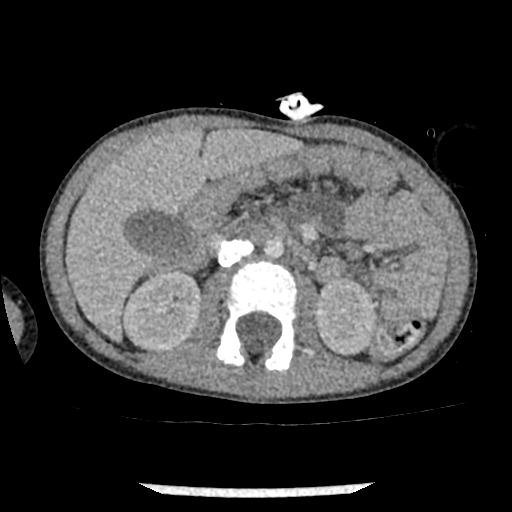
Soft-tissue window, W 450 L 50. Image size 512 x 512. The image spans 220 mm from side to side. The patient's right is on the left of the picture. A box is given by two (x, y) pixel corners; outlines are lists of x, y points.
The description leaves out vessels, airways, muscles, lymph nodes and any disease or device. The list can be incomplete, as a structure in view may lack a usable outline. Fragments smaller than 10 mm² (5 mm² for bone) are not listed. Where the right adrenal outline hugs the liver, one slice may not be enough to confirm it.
CT, axial slice, boy aged 6, IV contrast given.
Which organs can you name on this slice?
Liver, gallbladder, right kidney, large intestine, duodenum, small intestine and left kidney.
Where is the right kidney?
Outline (173, 272) (185, 274) (197, 284) (200, 304) (195, 325) (189, 335) (175, 347) (163, 350) (140, 347) (129, 338) (124, 329) (125, 308) (132, 295) (144, 283); 8.7 cm².
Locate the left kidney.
Outline (334, 280) (349, 280) (359, 284) (367, 292) (373, 305) (375, 322) (371, 338) (360, 351) (354, 354) (338, 353) (330, 349) (322, 341) (318, 332) (316, 313) (320, 291) (324, 285); 6.7 cm².
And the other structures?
Liver: outline (229, 128) (266, 131) (297, 139) (302, 144) (292, 151) (223, 177) (207, 178) (176, 211) (141, 205) (123, 216) (119, 227) (122, 240) (148, 263) (123, 301) (120, 311) (122, 340) (115, 341) (83, 312) (68, 277) (68, 232) (80, 198) (103, 167) (148, 138) (185, 129) (199, 129) (205, 136) (212, 130); 32.2 cm²
Gallbladder: outline (143, 207) (162, 209) (192, 223) (199, 237) (195, 254) (186, 261) (172, 262) (152, 259) (133, 250) (123, 239) (121, 226) (129, 212); 6.2 cm²
Large intestine: outline (316, 144) (348, 146) (379, 154) (394, 165) (397, 182) (390, 190) (360, 188) (332, 172) (321, 175) (305, 173) (278, 182) (267, 181) (237, 196) (215, 227) (207, 245) (208, 261) (201, 270) (195, 273) (171, 270) (144, 274) (151, 261) (179, 264) (195, 257) (200, 247) (200, 234) (183, 210) (205, 184); outline (401, 317) (422, 318) (426, 323) (423, 336) (415, 346) (402, 355) (388, 361) (375, 361) (370, 357) (368, 351) (376, 329) (382, 323); 17.4 cm²
Duodenum: outline (242, 221) (262, 224) (290, 236) (306, 247) (312, 253) (313, 259) (310, 261) (304, 260) (284, 242) (277, 238) (271, 238) (255, 243) (249, 237) (244, 235) (235, 235) (228, 237) (226, 235) (227, 229) (233, 224); 2.2 cm²
Small intestine: outline (365, 190) (388, 194) (406, 190) (415, 196) (439, 227) (447, 247) (447, 260) (439, 302) (431, 317) (399, 315) (383, 319) (381, 302) (384, 292) (372, 282) (375, 270) (397, 272) (402, 267) (402, 260) (418, 247) (416, 242) (381, 250) (361, 239) (331, 237) (307, 222) (296, 231) (288, 231) (272, 225) (266, 218) (268, 208) (285, 204) (297, 193) (319, 192) (347, 203); outline (323, 256) (334, 256) (342, 259) (345, 262) (351, 277) (335, 278) (322, 283) (318, 283) (316, 281) (315, 271) (318, 262); 21.6 cm²
Bones: outline (258, 262) (282, 267) (289, 273) (295, 286) (294, 317) (291, 323) (293, 348) (289, 365) (282, 370) (270, 369) (266, 365) (281, 335) (282, 325) (275, 316) (259, 309) (241, 315) (235, 322) (243, 361) (238, 365) (227, 363) (217, 354) (230, 317) (232, 280) (243, 267)
Skin surface: outline (199, 106) (232, 108) (299, 123) (321, 116) (342, 116) (365, 122) (407, 144) (458, 196) (475, 243) (475, 289) (459, 334) (434, 365) (406, 383) (363, 397) (317, 403) (246, 403) (176, 391) (119, 375) (83, 353) (46, 316) (39, 320) (31, 342) (25, 344) (17, 339) (1, 300) (7, 305) (24, 340) (31, 336) (34, 327) (32, 309) (20, 297) (10, 293) (1, 295) (1, 292) (12, 290) (32, 301) (39, 299) (40, 237) (44, 219) (60, 183) (74, 163) (99, 138) (121, 124) (156, 112)